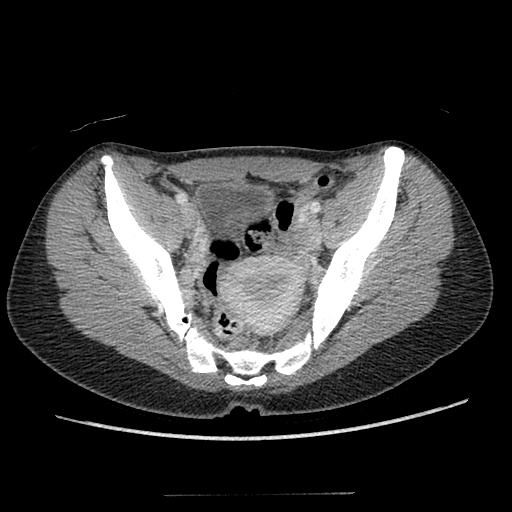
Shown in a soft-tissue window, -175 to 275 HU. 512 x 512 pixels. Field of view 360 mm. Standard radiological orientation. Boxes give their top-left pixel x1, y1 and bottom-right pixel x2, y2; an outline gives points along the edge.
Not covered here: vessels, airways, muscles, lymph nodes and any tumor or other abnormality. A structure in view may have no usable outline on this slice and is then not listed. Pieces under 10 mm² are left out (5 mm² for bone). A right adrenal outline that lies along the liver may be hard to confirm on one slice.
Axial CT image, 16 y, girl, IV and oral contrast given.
Outlined structures:
[{"structure": "bladder", "location": ["outline [208, 183, 255, 185, 269, 188, 273, 195, 271, 208, 262, 217, 246, 223, 235, 233, 218, 234, 210, 230, 203, 222, 195, 198, 195, 189, 201, 184]"], "area": "area 15.3 cm²"},
{"structure": "large bowel", "location": ["outline [321, 172, 332, 174, 335, 183, 317, 192, 298, 209, 290, 240, 277, 249, 241, 259, 222, 272, 219, 296, 224, 305, 241, 321, 242, 326, 240, 332, 233, 337, 217, 337, 212, 326, 213, 305, 198, 282, 198, 274, 210, 252, 210, 241, 216, 236, 236, 237, 245, 226, 269, 216, 278, 200, 295, 194]"], "area": "area 26.2 cm²"},
{"structure": "uterus with cervix", "location": ["outline [282, 254, 296, 259, 305, 269, 301, 299, 293, 318, 284, 328, 269, 335, 261, 335, 251, 330, 224, 301, 221, 292, 222, 275, 227, 268, 240, 262]"], "area": "area 25.4 cm²"},
{"structure": "bone", "location": ["outline [105, 156, 112, 161, 113, 174, 135, 219, 169, 254, 186, 314, 181, 320, 211, 345, 214, 371, 200, 372, 192, 369, 186, 342, 169, 326, 166, 313, 140, 268, 114, 235, 108, 221, 106, 167, 102, 161]", "outline [391, 147, 403, 152, 393, 218, 372, 255, 365, 260, 366, 272, 336, 324, 292, 373, 279, 372, 276, 361, 272, 359, 256, 374, 266, 378, 261, 385, 228, 383, 225, 379, 228, 375, 244, 381, 253, 375, 235, 371, 223, 352, 274, 354, 302, 342, 313, 332, 312, 318, 318, 287, 339, 244, 365, 221, 384, 174, 384, 153]"]},
{"structure": "body surface (skin)", "location": ["outline [385, 140, 404, 142, 414, 147, 451, 182, 483, 241, 493, 279, 491, 305, 481, 326, 452, 353, 398, 387, 353, 405, 318, 413, 265, 415, 248, 409, 235, 409, 212, 419, 170, 417, 121, 405, 72, 383, 38, 359, 12, 328, 6, 297, 23, 237, 49, 188, 89, 148, 115, 142, 159, 152, 224, 146, 343, 150]"]}]